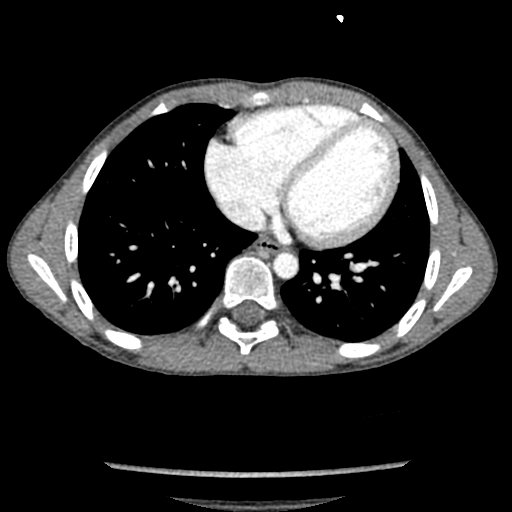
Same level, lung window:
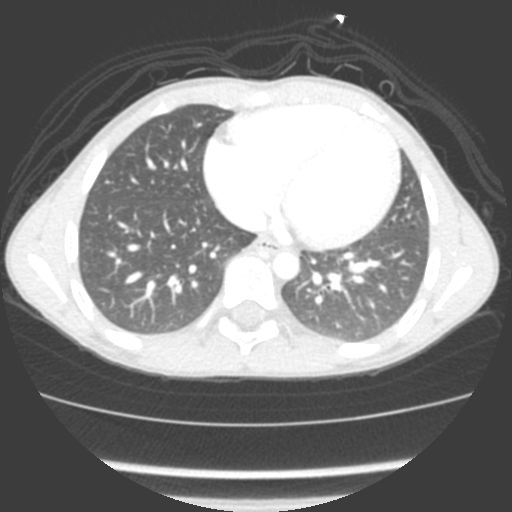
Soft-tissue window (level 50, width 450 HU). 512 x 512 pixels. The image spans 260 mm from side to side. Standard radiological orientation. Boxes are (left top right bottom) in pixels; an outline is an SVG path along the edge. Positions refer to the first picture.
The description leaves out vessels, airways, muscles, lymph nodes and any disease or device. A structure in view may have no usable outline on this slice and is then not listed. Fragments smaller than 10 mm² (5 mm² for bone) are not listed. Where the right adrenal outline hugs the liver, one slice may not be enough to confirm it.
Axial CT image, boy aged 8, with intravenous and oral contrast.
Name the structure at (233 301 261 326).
Spinal canal.
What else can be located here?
Right lung: outline M187 104H211L232 112L205 145L203 180L219 212L249 232L251 242L224 262L219 291L191 322L159 333L129 331L106 317L84 286L78 259L80 219L88 193L112 152L146 121Z with a hole M134 271L142 275L127 284L125 279Z with a hole M173 274L182 284V291L174 301L166 284Z with a hole M150 279L156 283L152 295L154 305L144 300L130 308L129 305L144 293Z; 65.3 cm²
Left lung: outline M402 153L419 180L429 235L425 269L413 300L393 323L366 339L353 341L310 328L290 310L282 298V287L299 273L302 251L346 248L380 223L400 185Z with a hole M346 251H352L359 261L369 257L377 259L380 264L363 274V283L349 282L347 262L339 259Z with a hole M312 271H318L324 277L330 271L340 272L350 299L335 290L318 292L319 287L310 279Z; 31.5 cm²
Heart: outline M296 105H328L365 116L386 130L395 143L398 180L391 201L367 230L348 241L314 245L244 227L227 216L212 195L205 154L220 131L233 120L251 112Z; 56.2 cm²
Esophagus: (255 239 280 253)
Bones: outline M30 254L37 256L46 263L54 279L65 296L64 300L60 298L33 268L28 259V256Z; (64 224 77 260); (72 282 91 318); outline M103 152L105 154L103 163L89 188L87 190H84L83 182L86 171L94 159Z; (106 330 139 349); outline M222 318L227 319L239 332L242 333L256 332L261 328L263 324L271 321L275 323L277 333L272 337L255 342L247 353H242L240 351V345L220 331L219 325L221 323L220 320Z; (224 257 275 308); (252 92 268 104); (340 343 377 357); (360 104 382 119); outline M421 300L424 302V306L419 317L403 335H399L398 330L400 321L410 308Z; outline M423 177L430 183L435 195L437 204V220L435 222L431 220L426 206V200L422 187Z; (424 251 439 287); outline M466 267H469L471 269L469 277L458 289L447 298L437 310H435V305L445 292L456 271L460 268Z
Skin surface: outline M295 77L336 80L361 88L383 101L416 132L476 215L493 245L496 275L486 298L463 320L410 355L370 369L311 376H186L147 371L109 359L70 336L21 294L6 262L14 230L84 148L115 118L148 95L181 82L207 78L270 81Z